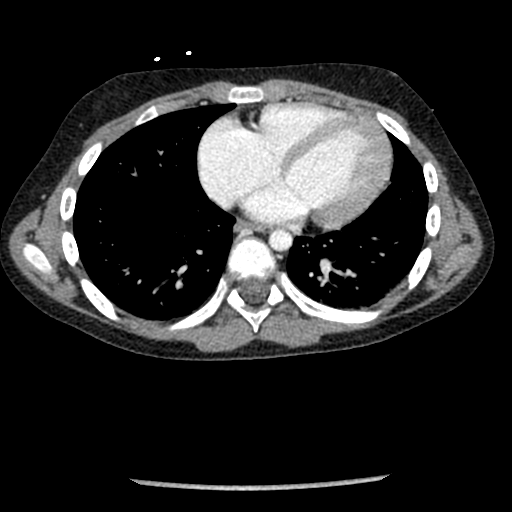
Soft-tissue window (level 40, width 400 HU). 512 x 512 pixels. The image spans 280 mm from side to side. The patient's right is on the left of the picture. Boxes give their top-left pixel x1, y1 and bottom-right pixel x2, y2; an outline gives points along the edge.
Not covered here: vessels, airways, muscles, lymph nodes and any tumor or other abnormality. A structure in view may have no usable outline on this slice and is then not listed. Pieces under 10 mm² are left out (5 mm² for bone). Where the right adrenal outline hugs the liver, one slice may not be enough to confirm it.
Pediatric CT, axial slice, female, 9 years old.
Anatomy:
Spinal canal: x1=241 y1=278 x2=266 y2=303
Right lung: outline [228, 105, 230, 108, 203, 130, 195, 150, 195, 172, 203, 193, 234, 220, 219, 278, 210, 292, 190, 305, 186, 313, 171, 311, 166, 317, 135, 313, 108, 296, 94, 282, 80, 256, 74, 234, 74, 212, 82, 183, 100, 155, 135, 128, 181, 110] with a hole [182, 256, 189, 263, 185, 274, 188, 285, 176, 295, 183, 300, 172, 304, 168, 299, 167, 285, 153, 296, 151, 289, 170, 275, 171, 267, 183, 262] with a hole [127, 265, 133, 269, 124, 278, 118, 270]
Left lung: outline [394, 138, 419, 165, 427, 193, 423, 235, 411, 266, 395, 278, 379, 281, 371, 274, 363, 274, 348, 265, 337, 266, 336, 257, 323, 254, 317, 259, 318, 270, 307, 272, 310, 287, 303, 289, 288, 273, 288, 259, 296, 239, 314, 240, 332, 232, 343, 234, 344, 228, 369, 209, 392, 184, 396, 157]; x1=331 y1=275 x2=340 y2=282
Heart: outline [282, 101, 312, 102, 349, 110, 375, 122, 387, 136, 391, 147, 387, 181, 370, 204, 351, 220, 324, 231, 288, 230, 234, 215, 214, 201, 202, 186, 198, 151, 209, 127, 240, 108]
Esophagus: x1=234 y1=220 x2=265 y2=231
Bones: outline [27, 245, 34, 246, 44, 255, 50, 266, 48, 270, 42, 270, 38, 268, 27, 258, 24, 253, 24, 249]; x1=60 y1=188 x2=75 y2=219; x1=62 y1=232 x2=78 y2=265; outline [98, 143, 100, 145, 99, 154, 90, 168, 84, 174, 80, 174, 78, 172, 78, 166, 80, 161, 85, 153, 91, 147]; outline [84, 279, 91, 283, 112, 305, 116, 317, 115, 319, 108, 317, 102, 313, 92, 303, 82, 287, 81, 282]; x1=136 y1=106 x2=157 y2=124; outline [222, 279, 225, 283, 225, 290, 219, 304, 212, 314, 192, 326, 175, 329, 171, 328, 172, 326, 195, 313, 208, 303, 218, 290, 218, 286]; outline [233, 290, 237, 292, 237, 294, 243, 301, 243, 305, 240, 307, 243, 310, 251, 313, 257, 313, 261, 310, 269, 309, 267, 314, 257, 324, 256, 331, 254, 330, 252, 324, 228, 302, 227, 298]; x1=229 y1=87 x2=265 y2=102; x1=230 y1=240 x2=273 y2=277; x1=268 y1=285 x2=283 y2=304; outline [283, 274, 300, 293, 319, 304, 344, 311, 377, 312, 377, 315, 368, 321, 360, 323, 338, 322, 312, 315, 304, 311, 286, 292, 281, 279]; outline [378, 113, 388, 116, 399, 124, 407, 134, 409, 142, 404, 142, 386, 129, 378, 119]; outline [426, 248, 430, 250, 429, 262, 421, 278, 411, 288, 409, 286, 410, 272, 418, 256]; x1=424 y1=163 x2=438 y2=191; x1=426 y1=205 x2=440 y2=235
Skin surface: outline [322, 62, 366, 64, 398, 75, 432, 110, 469, 172, 489, 218, 494, 248, 489, 269, 480, 284, 452, 310, 389, 339, 352, 349, 266, 359, 177, 360, 120, 349, 62, 323, 34, 306, 1, 272, 1, 217, 68, 112, 95, 87, 121, 74, 157, 68, 230, 68]